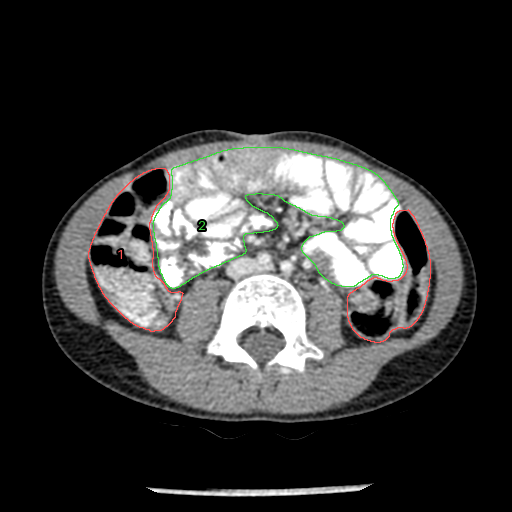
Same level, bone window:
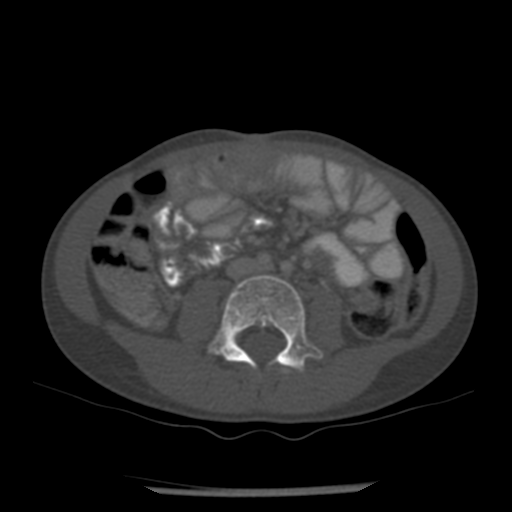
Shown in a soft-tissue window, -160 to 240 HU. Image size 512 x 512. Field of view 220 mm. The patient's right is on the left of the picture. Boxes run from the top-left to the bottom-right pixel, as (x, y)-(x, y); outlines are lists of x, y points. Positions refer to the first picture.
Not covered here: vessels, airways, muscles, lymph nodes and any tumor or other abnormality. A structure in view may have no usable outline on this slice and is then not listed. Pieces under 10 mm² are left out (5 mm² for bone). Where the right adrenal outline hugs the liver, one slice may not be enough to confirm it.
CT, axial slice, male, 5 years old, IV and oral contrast given.
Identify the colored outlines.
1: large intestine
2: small intestine
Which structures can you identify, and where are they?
| Label | Position |
|---|---|
| Small intestine | outline (243, 147) (294, 149) (343, 160) (377, 174) (398, 201) (390, 219) (390, 229) (402, 259) (400, 275) (387, 278) (372, 274) (354, 286) (331, 283) (318, 272) (301, 246) (309, 236) (340, 230) (343, 224) (330, 217) (311, 215) (277, 195) (256, 193) (245, 197) (253, 206) (271, 215) (277, 227) (246, 233) (243, 236) (245, 253) (200, 273) (178, 287) (169, 287) (158, 266) (152, 223) (161, 205) (170, 197) (171, 169) (222, 150); 43.1 cm² |
| Large intestine | outline (155, 168) (167, 170) (169, 190) (156, 206) (149, 223) (152, 266) (155, 275) (169, 291) (183, 293) (172, 321) (161, 330) (150, 331) (130, 322) (104, 296) (94, 277) (88, 251) (116, 195) (135, 177); outline (408, 209) (419, 226) (429, 253) (430, 278) (425, 304) (411, 326) (393, 329) (383, 341) (370, 341) (352, 329) (347, 317) (347, 296) (373, 277) (391, 281) (405, 273) (406, 261) (394, 236) (392, 223) (397, 211); 27.2 cm² |
| Bones | outline (254, 274) (274, 276) (280, 282) (291, 285) (300, 297) (304, 309) (304, 331) (322, 353) (319, 359) (307, 358) (301, 371) (277, 362) (269, 364) (286, 345) (283, 333) (271, 323) (261, 326) (257, 320) (235, 338) (236, 343) (255, 362) (255, 368) (245, 362) (228, 361) (221, 354) (208, 351) (221, 326) (228, 296) (238, 283) |
| Skin surface | outline (202, 130) (256, 134) (308, 131) (328, 135) (399, 170) (433, 195) (463, 236) (476, 278) (473, 320) (461, 348) (450, 363) (424, 386) (390, 405) (352, 417) (308, 423) (210, 421) (178, 415) (124, 397) (75, 365) (54, 338) (43, 304) (44, 259) (58, 223) (73, 203) (104, 177) (172, 138) |